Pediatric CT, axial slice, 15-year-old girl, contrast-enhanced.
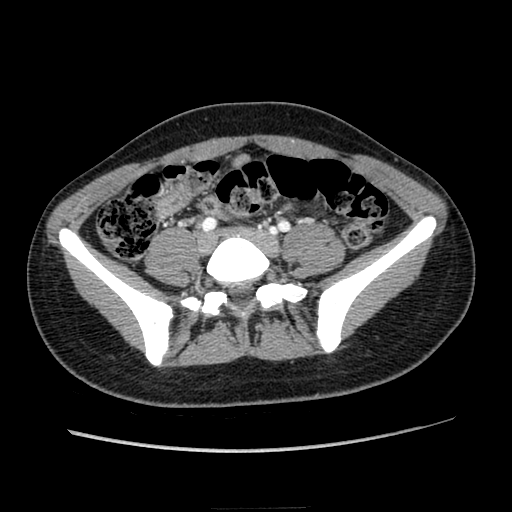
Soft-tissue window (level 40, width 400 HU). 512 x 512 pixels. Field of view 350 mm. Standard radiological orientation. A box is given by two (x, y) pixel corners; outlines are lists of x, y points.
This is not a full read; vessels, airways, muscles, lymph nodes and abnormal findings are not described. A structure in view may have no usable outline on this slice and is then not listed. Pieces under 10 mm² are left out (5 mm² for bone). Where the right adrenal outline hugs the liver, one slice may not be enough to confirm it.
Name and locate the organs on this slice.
- Large bowel: outline (148, 172) (158, 174) (162, 182) (162, 192) (154, 199) (158, 211) (158, 226) (145, 253) (140, 258) (122, 260) (115, 257) (101, 241) (96, 228) (96, 214) (105, 201) (121, 197) (134, 178); outline (270, 153) (343, 160) (386, 193) (389, 212) (383, 228) (374, 231) (365, 246) (351, 249) (345, 243) (342, 231) (352, 220) (330, 210) (320, 194) (309, 200) (276, 198) (253, 215) (230, 219) (221, 219) (199, 209) (198, 203) (213, 190) (223, 174)
- Small bowel: outline (202, 159) (215, 159) (220, 162) (221, 165) (217, 175) (208, 187) (195, 196) (188, 204) (162, 221) (160, 208) (156, 202) (165, 191) (161, 175) (162, 168) (166, 164) (192, 164); (232, 152)-(250, 165); (283, 202)-(293, 215)
- Bone: outline (62, 229) (73, 232) (86, 249) (117, 278) (171, 308) (172, 316) (168, 323) (167, 349) (159, 364) (153, 364) (147, 358) (141, 328) (129, 306) (60, 243) (59, 233); outline (212, 291) (223, 292) (226, 295) (226, 301) (222, 302) (218, 306) (217, 308) (219, 311) (216, 314) (205, 313) (202, 311) (200, 306) (196, 310) (193, 310) (181, 303) (181, 301) (186, 298) (194, 297) (200, 302) (199, 305) (201, 307) (204, 304) (204, 296); (206, 237)-(269, 282); (256, 283)-(306, 308); outline (430, 216) (435, 220) (435, 227) (431, 234) (376, 276) (355, 297) (344, 317) (339, 343) (331, 351) (326, 351) (317, 334) (319, 301) (323, 292) (340, 280) (372, 264) (397, 245) (421, 220)
- Body surface (skin): outline (228, 102) (290, 102) (327, 112) (426, 172) (451, 198) (467, 226) (473, 245) (473, 293) (459, 324) (418, 366) (391, 381) (342, 397) (251, 407) (169, 409) (124, 401) (102, 393) (73, 376) (51, 354) (34, 322) (26, 287) (30, 245) (49, 202) (72, 180) (156, 124) (194, 108)